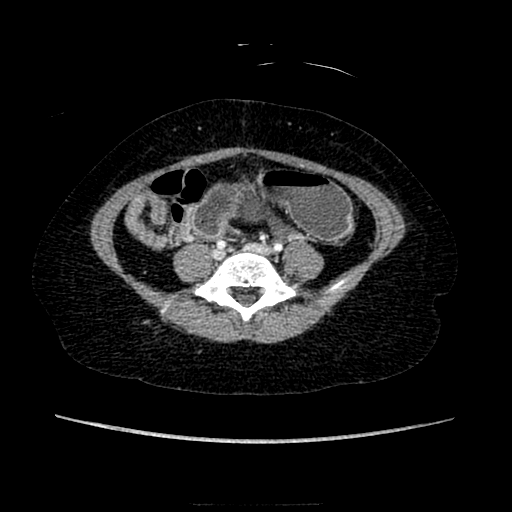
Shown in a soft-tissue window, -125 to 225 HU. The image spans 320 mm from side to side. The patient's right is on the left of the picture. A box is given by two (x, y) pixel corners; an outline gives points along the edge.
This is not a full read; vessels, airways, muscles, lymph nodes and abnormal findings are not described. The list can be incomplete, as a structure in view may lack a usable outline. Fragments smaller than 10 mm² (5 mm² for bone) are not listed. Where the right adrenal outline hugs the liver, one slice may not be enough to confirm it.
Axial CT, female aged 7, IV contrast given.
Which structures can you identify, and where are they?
[{"structure": "small intestine", "location": ["outline (190, 166) (201, 169) (208, 179) (205, 191) (189, 212) (189, 228) (198, 240) (163, 251) (154, 251) (126, 228) (124, 216) (128, 205) (159, 175) (175, 168)"]},
{"structure": "large intestine", "location": ["(190, 181)-(244, 240)", "outline (272, 168) (311, 172) (337, 184) (352, 203) (351, 230) (337, 240) (322, 239) (302, 230) (284, 207) (269, 200) (260, 189) (259, 175) (264, 170)"]},
{"structure": "urinary bladder", "location": ["(240, 192)-(267, 222)"]},
{"structure": "bones", "location": ["outline (253, 253) (265, 258) (282, 282) (291, 288) (295, 294) (273, 305) (256, 310) (245, 320) (236, 309) (227, 305) (220, 305) (213, 300) (209, 301) (195, 293) (196, 289) (206, 283) (224, 262) (237, 256) (247, 257) with a hole (250, 284) (259, 285) (265, 291) (249, 307) (240, 305) (226, 292) (226, 288) (230, 285) (247, 286)"]},
{"structure": "skin surface", "location": ["outline (216, 98) (259, 100) (308, 108) (344, 120) (384, 144) (436, 202) (453, 234) (457, 270) (452, 286) (437, 305) (437, 338) (416, 365) (374, 383) (345, 385) (310, 394) (250, 397) (174, 391) (111, 377) (80, 365) (65, 351) (32, 283) (34, 255) (46, 226) (82, 178) (124, 138) (163, 114)"]}]